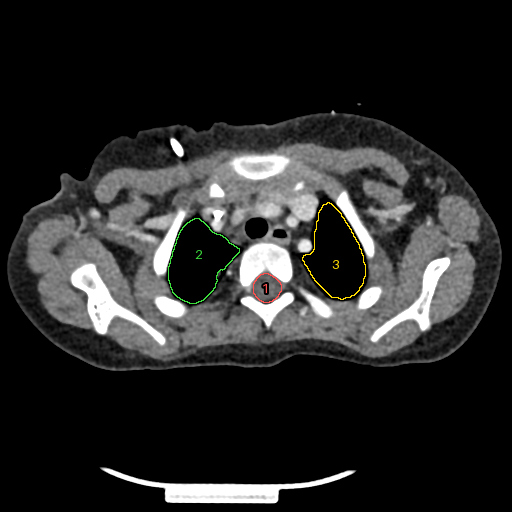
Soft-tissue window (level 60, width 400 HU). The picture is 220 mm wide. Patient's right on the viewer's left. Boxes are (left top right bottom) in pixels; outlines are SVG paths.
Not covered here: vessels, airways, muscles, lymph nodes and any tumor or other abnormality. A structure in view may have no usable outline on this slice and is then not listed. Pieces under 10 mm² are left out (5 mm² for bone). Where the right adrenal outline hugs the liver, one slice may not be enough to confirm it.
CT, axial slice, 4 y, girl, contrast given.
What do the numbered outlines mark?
1: spinal canal
2: right lung
3: left lung
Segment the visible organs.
Right lung: outline M194 218H199L213 232L225 237L239 248V252L224 269L217 273L213 290L203 300L189 303L172 292L168 280V266L180 230Z
Spinal canal: (253 273 281 302)
Esophagus: (265 225 291 245)
Left lung: outline M327 202L341 213L351 229L365 264V276L359 290L354 295L343 299L331 297L314 280L302 260L303 255L309 254L314 248L318 212Z
Bones: outline M85 264H93L95 266V270L111 298L118 305L142 319L162 335L165 340L162 344L139 324L119 315H114L111 318L104 333H100L96 330L87 310V293L75 286L71 281L72 274Z; outline M180 211L184 212V215L175 235L165 270L163 273L158 274L155 271L153 264L155 253L164 240L174 219Z; (155 296 184 317); (210 183 223 197); (231 155 288 179); (240 243 291 286); outline M285 293H290L293 299L273 317L269 325H267L265 321L257 313L243 304L241 301L242 298L251 297L262 304H270Z; (306 294 331 317); outline M342 192H345L347 199L355 214L373 243V254L371 256L367 254L355 229L337 203V199Z; (358 287 381 308); outline M445 257L448 258L450 262L438 278L431 296L428 311V326L425 329H421L415 319L408 318L398 322L375 341H373L371 337L377 329L406 310L420 297L423 286V275L429 263Z
Skin surface: outline M316 112L361 114L406 132L442 156L463 176L487 211L501 250L499 276L481 320L461 345L448 355L423 363L387 367L302 356L263 367L209 365L118 371L87 363L55 345L34 326L16 302L4 267L22 219L37 204L54 194L63 174L78 180L85 178L98 153L113 140L172 124L202 130L215 124L274 122Z